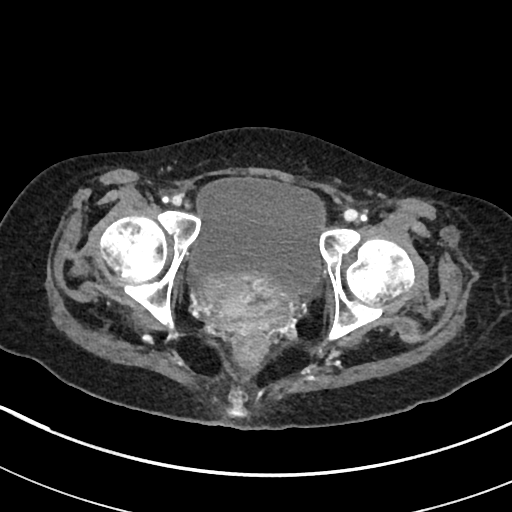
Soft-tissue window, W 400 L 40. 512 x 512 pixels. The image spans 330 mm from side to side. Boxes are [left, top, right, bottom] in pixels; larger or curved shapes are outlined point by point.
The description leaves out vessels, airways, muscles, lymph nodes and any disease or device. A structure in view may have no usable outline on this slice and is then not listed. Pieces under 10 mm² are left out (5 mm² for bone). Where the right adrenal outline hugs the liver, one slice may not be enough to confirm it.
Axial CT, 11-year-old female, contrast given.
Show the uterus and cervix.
Outline 241,273 255,274 268,281 279,293 295,298 298,303 297,311 282,325 258,332 230,332 207,324 201,316 196,282 200,279.
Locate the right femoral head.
Outline 128,216 142,216 153,221 158,225 165,239 166,257 161,270 153,277 142,281 128,279 115,272 100,253 100,242 105,230 116,220.
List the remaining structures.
Urinary bladder: outline 238,177 297,186 314,193 321,201 324,220 317,235 319,276 315,285 306,291 288,295 265,277 247,271 212,276 190,273 191,253 203,225 202,214 196,204 198,192 215,180
Rectum: outline 251,335 263,337 268,342 268,352 259,365 250,370 245,370 235,364 232,357 232,350 237,342
Left femoral head: outline 374,239 392,242 405,250 414,270 412,285 380,306 370,305 356,296 348,285 346,277 347,269 358,259 359,247
Other bones: outline 167,211 189,214 200,221 199,231 185,250 175,272 169,293 172,326 168,323 162,323 124,289 127,285 136,286 159,282 169,270 174,257 175,232 170,233 158,219 159,214; outline 236,391 242,392 242,396 245,398 241,406 243,414 240,416 233,416 229,412 229,410 233,406 230,397; outline 335,229 353,230 359,234 359,240 347,252 341,255 339,275 341,288 346,299 355,304 379,308 381,314 372,321 340,337 331,339 330,332 336,314 336,300 328,264 320,251 320,237 323,233
Skin surface: outline 249,126 308,134 416,180 480,198 509,212 510,361 443,399 395,415 329,427 243,431 177,421 114,405 67,385 30,359 1,351 0,220 35,177 50,166 76,156 145,150 220,130